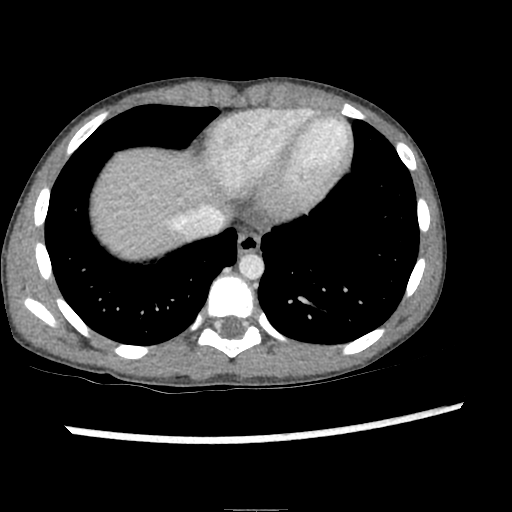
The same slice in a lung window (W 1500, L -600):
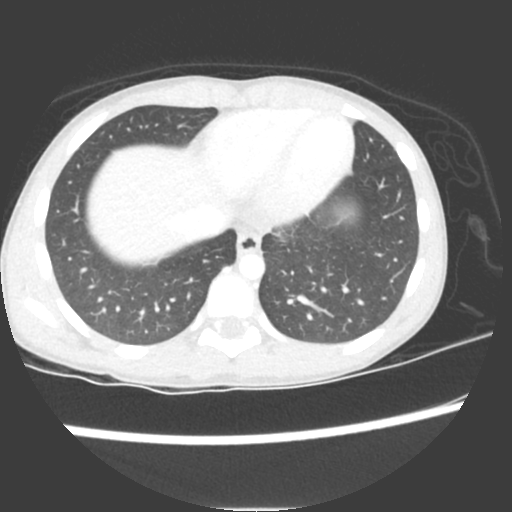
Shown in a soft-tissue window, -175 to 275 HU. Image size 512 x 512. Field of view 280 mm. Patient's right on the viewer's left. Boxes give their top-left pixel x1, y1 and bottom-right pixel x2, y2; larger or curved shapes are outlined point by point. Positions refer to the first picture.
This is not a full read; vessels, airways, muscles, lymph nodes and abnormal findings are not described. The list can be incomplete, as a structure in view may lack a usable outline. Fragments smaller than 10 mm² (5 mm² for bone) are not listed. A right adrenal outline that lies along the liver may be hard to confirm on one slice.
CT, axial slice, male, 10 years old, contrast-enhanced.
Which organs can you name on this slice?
Right lung, liver, heart, spinal canal, esophagus and left lung.
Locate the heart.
Outline [258, 108, 326, 110, 344, 118, 351, 131, 352, 151, 346, 171, 315, 205, 283, 221, 268, 221, 244, 201, 217, 193, 200, 164, 204, 135, 214, 123, 233, 112].
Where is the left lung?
Outline [355, 120, 372, 126, 393, 147, 411, 177, 419, 229, 417, 256, 397, 306, 380, 325, 342, 343, 293, 339, 270, 322, 260, 304, 258, 287, 266, 268, 260, 245, 263, 236, 274, 228, 312, 214, 352, 171, 352, 124] with a hole [299, 295, 316, 307, 300, 302, 297, 299].
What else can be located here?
Right lung: outline [145, 104, 190, 108, 212, 106, 218, 113, 185, 147, 134, 145, 113, 151, 97, 172, 87, 197, 87, 221, 91, 235, 114, 260, 142, 266, 155, 264, 184, 246, 217, 236, 230, 228, 237, 236, 237, 252, 235, 262, 225, 265, 212, 279, 205, 302, 182, 331, 158, 343, 135, 345, 95, 331, 70, 306, 56, 282, 46, 248, 44, 225, 52, 187, 80, 145, 111, 118]
Liver: outline [143, 148, 194, 153, 208, 186, 217, 196, 233, 205, 230, 223, 219, 230, 225, 218, 218, 209, 211, 205, 191, 207, 173, 214, 166, 223, 171, 232, 186, 237, 182, 243, 142, 259, 126, 259, 114, 253, 96, 234, 90, 197, 115, 155]
Spinal canal: outline [227, 316, 236, 316, 239, 318, 244, 331, 240, 337, 222, 337, 222, 323, 224, 318]
Esophagus: outline [251, 232, 258, 235, 260, 239, 260, 246, 257, 250, 253, 252, 241, 252, 238, 246, 238, 239, 241, 236]
Skeleton: outline [27, 298, 35, 300, 43, 305, 53, 316, 55, 324, 51, 326, 30, 311, 24, 303, 24, 301]; outline [44, 188, 46, 188, 49, 192, 47, 211, 43, 221, 39, 225, 36, 225, 33, 217, 34, 207, 39, 193]; outline [38, 243, 44, 246, 49, 258, 51, 268, 49, 277, 47, 279, 41, 275, 35, 259, 35, 247]; outline [58, 299, 61, 299, 65, 302, 79, 317, 87, 328, 87, 335, 84, 335, 77, 330, 66, 319, 58, 307]; outline [103, 113, 106, 113, 106, 115, 94, 130, 75, 149, 68, 153, 67, 147, 76, 132, 96, 116]; outline [121, 345, 144, 347, 147, 349, 147, 352, 139, 358, 124, 358, 115, 351, 116, 348]; x1=192 y1=315 x2=201 y2=329; outline [250, 326, 253, 326, 258, 330, 258, 333, 260, 335, 259, 343, 241, 351, 233, 357, 230, 357, 213, 346, 205, 344, 201, 345, 198, 342, 202, 332, 207, 328, 214, 331, 221, 338, 230, 340, 241, 339]; outline [223, 277, 237, 278, 245, 283, 252, 296, 252, 309, 249, 315, 245, 317, 239, 317, 233, 314, 214, 316, 208, 313, 209, 295, 212, 286, 219, 278]; outline [262, 313, 265, 316, 268, 323, 284, 339, 281, 340, 271, 335, 264, 329, 259, 322, 259, 317]; x1=341 y1=104 x2=363 y2=118; outline [379, 329, 383, 330, 382, 334, 377, 340, 365, 349, 353, 354, 344, 353, 344, 348, 348, 344, 370, 332]; x1=397 y1=143 x2=416 y2=169; outline [420, 259, 423, 259, 424, 261, 424, 270, 417, 287, 410, 295, 408, 295, 408, 281, 414, 267]; x1=418 y1=199 x2=430 y2=231
Outer skin contour: outline [186, 77, 223, 80, 287, 77, 327, 84, 372, 103, 409, 135, 422, 154, 437, 191, 446, 247, 439, 297, 428, 318, 411, 336, 360, 369, 313, 384, 267, 389, 131, 385, 55, 363, 28, 350, 17, 340, 1, 300, 1, 238, 39, 160, 59, 133, 95, 103, 135, 86]